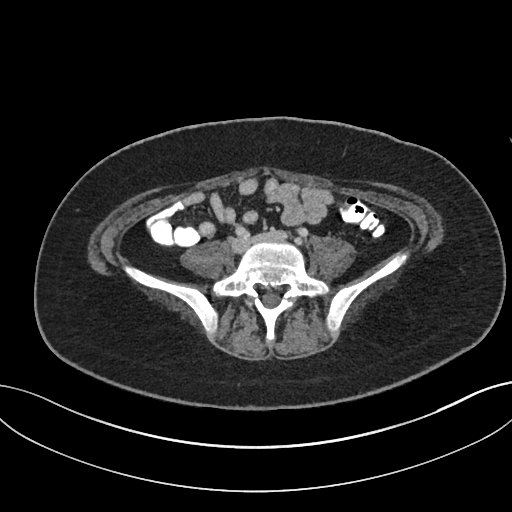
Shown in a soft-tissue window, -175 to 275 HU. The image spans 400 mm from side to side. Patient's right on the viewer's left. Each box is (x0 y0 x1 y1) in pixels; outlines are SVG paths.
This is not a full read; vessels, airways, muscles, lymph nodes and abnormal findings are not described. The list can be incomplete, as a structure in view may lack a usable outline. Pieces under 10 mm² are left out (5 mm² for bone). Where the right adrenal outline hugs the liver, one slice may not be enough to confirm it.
Axial CT, 15 y, boy, with contrast.
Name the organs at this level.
Small intestine and large intestine.
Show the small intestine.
Outline M196 191H201L205 194L203 200L199 203H192L182 210H176L172 216L168 218L172 229L173 230L177 226H191L196 229L200 222L210 221L216 228L215 233L210 238L205 236L201 237L196 243L187 247L156 243L147 231L146 221L153 215Z; outline M212 192L217 193L221 204L224 208H233L235 213V219L232 223H223L217 218L210 202V194Z; outline M247 179H255L257 181L256 190L247 195L240 194L239 183Z; outline M249 210L257 212L258 216L254 223H246L243 220V214Z; outline M270 178H275L280 184L293 183L304 188L327 189L331 192L333 203L326 206L327 214L318 223H308L304 221L293 226H286L282 224L280 220L284 206L279 201L270 203L266 201L264 183Z.
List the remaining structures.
- Large intestine: outline M349 195L357 197L363 205L378 214L380 222L385 227L384 232L379 237H372L369 231L357 224L346 222L342 218L339 211V207L346 197Z
- Skeleton: outline M126 268L138 270L169 284L197 290L205 297L215 312V323H212L210 326L211 329L208 330L194 309L186 301L169 291L141 283L133 277L126 270Z; outline M264 242L293 246L301 255L306 274L327 287V290L321 293L288 297L286 299L291 305L276 317L271 339L267 337L265 320L253 296L244 292L236 296L224 295L214 290L217 282L237 270L242 258L251 247Z with a hole M256 282L264 285L288 283L291 288L285 293V298L278 306L268 309L262 305L252 287Z; outline M402 256L404 257L403 260L393 271L376 279L362 289L355 296L343 314L337 328L333 329L328 325V315L330 312L332 300L340 290L367 279L394 258Z
- Outer skin contour: outline M270 116L329 120L376 130L436 152L467 178L493 217L505 261L503 300L485 336L466 353L387 391L333 405L272 411H232L163 401L115 387L60 360L48 347L38 328L34 311V278L48 225L75 183L110 154L144 138L193 124Z